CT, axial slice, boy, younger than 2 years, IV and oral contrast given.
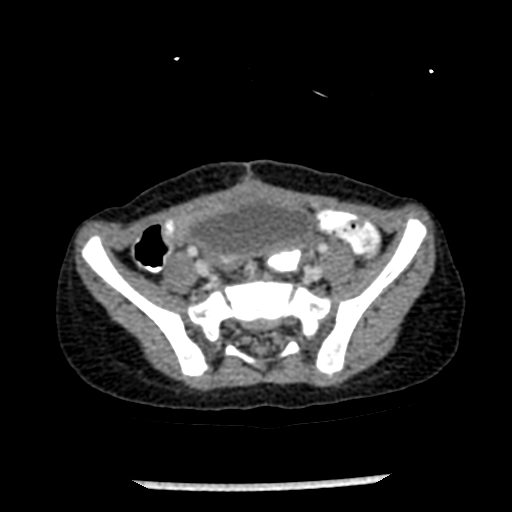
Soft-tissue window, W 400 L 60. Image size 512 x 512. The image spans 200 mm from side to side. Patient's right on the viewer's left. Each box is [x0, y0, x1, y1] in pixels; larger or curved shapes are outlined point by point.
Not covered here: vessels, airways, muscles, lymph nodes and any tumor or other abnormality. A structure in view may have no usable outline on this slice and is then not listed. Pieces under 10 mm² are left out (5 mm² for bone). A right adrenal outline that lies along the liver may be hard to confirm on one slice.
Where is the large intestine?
At [266, 247, 302, 273]; outline 321,208 347,210 359,214 373,222 381,233 379,249 372,256 361,260 353,253 347,242 335,235 322,231 318,227 315,212.
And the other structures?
Small intestine: [130, 217, 186, 272]
Urinary bladder: outline 248,194 281,198 308,210 314,221 310,238 223,269 196,244 178,233 177,223 182,217
Skeleton: outline 94,236 100,239 101,245 114,268 135,291 156,306 176,313 180,317 187,337 199,348 204,357 207,368 200,375 186,375 181,369 178,357 169,340 158,325 127,297 111,286 87,262 82,255 82,250; outline 256,281 291,284 290,300 299,287 304,288 319,298 329,300 329,310 317,321 317,328 311,335 303,332 302,321 292,314 275,319 260,317 248,321 233,316 227,317 219,322 218,336 213,341 206,336 202,326 190,318 188,309 205,301 214,292 220,292 230,307 226,287; [226, 345, 253, 362]; [282, 341, 298, 355]; outline 410,219 418,220 426,230 416,252 360,316 347,342 342,367 331,374 321,371 316,365 318,353 323,342 334,329 340,302 360,295 381,273 395,253
Outer skin contour: outline 259,159 290,162 342,174 392,194 415,199 432,212 443,230 465,294 459,343 451,360 429,379 398,391 295,409 273,406 219,410 158,407 114,397 83,381 62,353 55,316 58,275 76,228 92,215 106,208 121,206 159,182 197,166 226,160